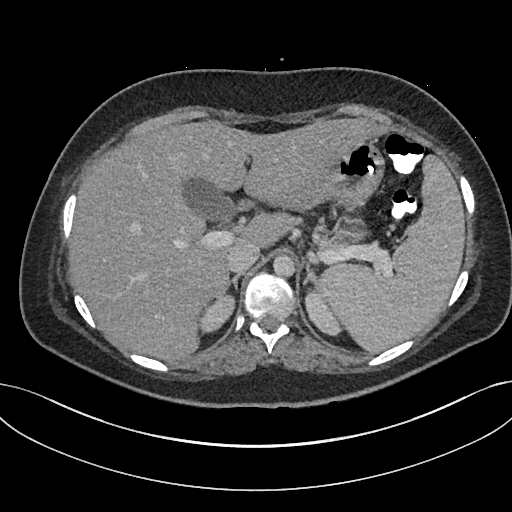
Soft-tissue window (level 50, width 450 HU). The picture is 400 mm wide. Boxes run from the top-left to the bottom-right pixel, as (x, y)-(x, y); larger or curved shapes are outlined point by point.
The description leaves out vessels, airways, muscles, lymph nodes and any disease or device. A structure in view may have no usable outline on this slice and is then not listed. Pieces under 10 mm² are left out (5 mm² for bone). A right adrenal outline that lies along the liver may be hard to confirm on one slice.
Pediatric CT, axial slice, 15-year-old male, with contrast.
Structures:
- Spinal canal: (259, 314)-(278, 330)
- Liver: outline (347, 118) (374, 120) (386, 125) (388, 130) (350, 145) (336, 160) (324, 185) (303, 208) (303, 221) (272, 247) (261, 248) (248, 268) (227, 273) (227, 282) (200, 310) (198, 345) (193, 351) (171, 361) (136, 353) (99, 326) (78, 283) (72, 240) (80, 188) (100, 159) (141, 134) (197, 121) (271, 135) with a hole (187, 173) (203, 175) (220, 187) (235, 203) (237, 211) (234, 217) (226, 222) (208, 223) (192, 214) (183, 204) (178, 188) (180, 177)
- Gallbladder: (180, 175)-(235, 221)
- Spleen: outline (427, 155) (436, 156) (444, 163) (459, 190) (464, 219) (464, 247) (459, 271) (445, 305) (430, 322) (410, 338) (374, 354) (346, 330) (326, 301) (318, 278) (326, 269) (343, 263) (368, 266) (387, 279) (394, 276) (393, 254) (407, 240) (409, 230) (422, 213) (422, 163)
- Stomach: outline (362, 140) (372, 143) (378, 149) (385, 165) (383, 176) (370, 197) (361, 205) (352, 208) (344, 208) (332, 200) (326, 200) (314, 207) (307, 208) (329, 181) (336, 163) (342, 155)
- Duodenum: (236, 198)-(254, 212)
- Large intestine: (384, 132)-(425, 174); (390, 186)-(417, 219)
- Right adrenal gland: outline (238, 273) (241, 274) (237, 278) (237, 289) (235, 289) (232, 282) (223, 293) (222, 291) (228, 282)
- Left adrenal gland: outline (310, 270) (314, 271) (319, 292) (315, 292) (313, 284) (309, 279) (303, 284) (303, 281)
- Right kidney: (199, 294)-(235, 332)
- Left kidney: outline (311, 292) (321, 296) (336, 319) (339, 325) (339, 330) (337, 333) (332, 335) (326, 333) (315, 325) (310, 319) (306, 308) (305, 298) (306, 295)
- Bones: (64, 196)-(75, 234); outline (77, 296) (82, 299) (87, 307) (93, 321) (93, 325) (86, 321) (76, 307) (75, 298); outline (134, 355) (143, 356) (146, 358) (156, 360) (164, 365) (166, 368) (164, 370) (160, 370) (141, 365) (133, 360) (132, 356); (237, 318)-(243, 327); outline (261, 274) (267, 274) (276, 278) (280, 278) (288, 285) (291, 290) (291, 294) (288, 295) (285, 292) (283, 292) (276, 301) (270, 297) (263, 298) (258, 305) (254, 304) (252, 306) (254, 309) (264, 309) (264, 311) (260, 315) (255, 316) (248, 310) (246, 306) (246, 290) (250, 282) (255, 277); outline (253, 323) (255, 323) (265, 334) (275, 333) (282, 325) (285, 325) (288, 328) (288, 331) (276, 340) (271, 350) (269, 351) (266, 343) (259, 336) (251, 332) (250, 326); outline (406, 342) (410, 342) (411, 344) (402, 353) (381, 363) (373, 365) (371, 364) (371, 361) (373, 359) (385, 351); outline (463, 272) (467, 274) (467, 281) (460, 294) (451, 303) (450, 299) (452, 292) (458, 278); outline (463, 178) (469, 185) (473, 196) (472, 211) (468, 210) (462, 193) (460, 182)
- Skin surface: outline (308, 68) (360, 68) (406, 80) (440, 102) (473, 139) (495, 179) (510, 219) (511, 309) (501, 326) (484, 341) (382, 389) (343, 401) (299, 409) (213, 409) (173, 403) (108, 381) (38, 344) (26, 327) (20, 309) (19, 281) (24, 242) (52, 168) (89, 115) (119, 91) (169, 72)